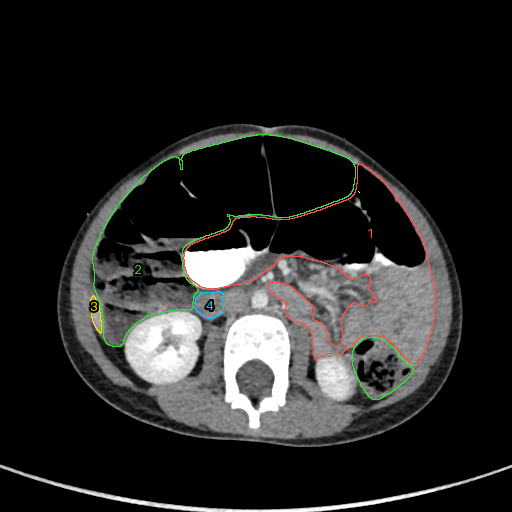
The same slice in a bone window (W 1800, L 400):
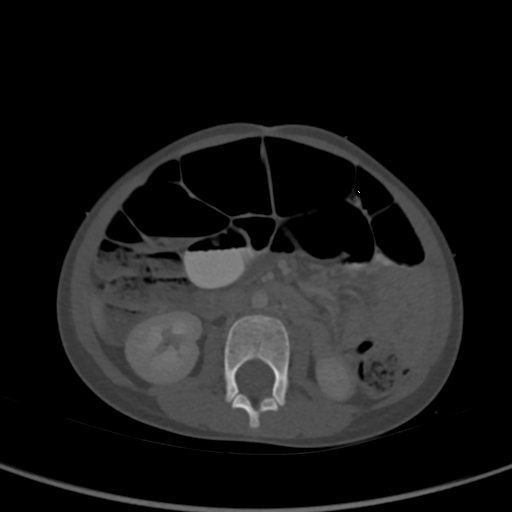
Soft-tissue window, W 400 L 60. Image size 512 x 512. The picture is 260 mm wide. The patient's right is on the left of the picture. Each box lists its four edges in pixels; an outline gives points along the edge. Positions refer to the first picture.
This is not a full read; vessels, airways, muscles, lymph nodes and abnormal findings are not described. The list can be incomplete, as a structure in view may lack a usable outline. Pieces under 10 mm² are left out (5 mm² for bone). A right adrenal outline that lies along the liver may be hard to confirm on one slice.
Pediatric CT, axial slice, girl aged 6, contrast given.
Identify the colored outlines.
1: small bowel
2: large bowel
3: liver
4: duodenum
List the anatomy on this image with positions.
| Organ or tissue | Where |
|---|---|
| Liver | left=90, top=295, right=101, bottom=333 |
| Large bowel | outline (257, 134) (292, 138) (349, 158) (355, 166) (351, 193) (289, 217) (230, 215) (225, 229) (196, 239) (182, 250) (183, 272) (198, 289) (193, 297) (193, 307) (149, 315) (128, 331) (120, 346) (107, 344) (103, 337) (101, 305) (93, 286) (92, 255) (116, 206) (144, 175) (162, 161) (173, 156) (180, 159) (191, 150); outline (365, 337) (385, 340) (413, 368) (410, 376) (403, 383) (379, 399) (372, 399) (367, 395) (360, 385) (352, 365) (352, 350) (356, 343) |
| Right kidney | outline (177, 311) (195, 315) (201, 324) (201, 333) (195, 342) (198, 350) (195, 363) (184, 377) (171, 383) (148, 381) (137, 374) (128, 363) (125, 354) (126, 339) (131, 330) (142, 321) |
| Small bowel | outline (359, 163) (378, 175) (391, 189) (415, 224) (426, 249) (434, 284) (434, 319) (427, 345) (417, 363) (409, 362) (392, 343) (378, 335) (360, 337) (341, 354) (328, 353) (314, 358) (309, 329) (286, 315) (285, 302) (273, 295) (267, 286) (273, 281) (281, 282) (302, 295) (313, 306) (312, 317) (324, 325) (329, 341) (338, 345) (342, 337) (341, 317) (347, 307) (352, 302) (365, 306) (370, 300) (376, 300) (368, 289) (370, 277) (366, 274) (352, 279) (326, 263) (291, 255) (281, 257) (249, 282) (219, 288) (201, 287) (186, 274) (185, 249) (194, 242) (227, 230) (235, 218) (288, 219) (349, 198) (356, 188) |
| Duodenum | outline (216, 291) (223, 293) (223, 309) (221, 313) (215, 317) (204, 317) (195, 308) (195, 298) (203, 292) |
| Left kidney | outline (329, 355) (336, 356) (343, 360) (352, 370) (355, 379) (353, 392) (347, 398) (342, 400) (334, 400) (328, 397) (320, 387) (317, 380) (316, 365) (321, 358) |
| Bone | outline (257, 314) (281, 322) (287, 332) (289, 358) (284, 403) (275, 410) (262, 412) (259, 415) (259, 424) (252, 427) (248, 414) (243, 409) (232, 406) (226, 399) (224, 350) (231, 326) (245, 316) with a hole (256, 357) (265, 362) (274, 374) (272, 393) (257, 409) (238, 390) (235, 381) (238, 368) (245, 361) |
| Body surface (skin) | outline (230, 125) (265, 130) (309, 127) (334, 134) (352, 144) (409, 190) (439, 228) (459, 279) (462, 308) (460, 341) (451, 370) (441, 388) (419, 412) (403, 423) (370, 439) (338, 446) (299, 447) (194, 437) (144, 423) (116, 409) (98, 396) (72, 365) (58, 325) (58, 285) (66, 254) (82, 222) (100, 198) (140, 164) (189, 136) |